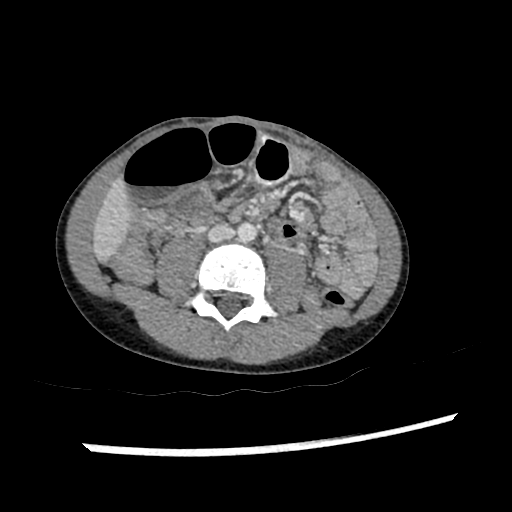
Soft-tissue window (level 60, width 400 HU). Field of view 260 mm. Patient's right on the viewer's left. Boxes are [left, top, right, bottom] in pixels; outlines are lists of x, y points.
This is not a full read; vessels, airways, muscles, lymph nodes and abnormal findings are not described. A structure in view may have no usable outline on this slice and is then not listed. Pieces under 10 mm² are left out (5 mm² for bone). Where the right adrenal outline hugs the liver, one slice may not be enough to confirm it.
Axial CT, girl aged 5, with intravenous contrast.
Anatomy:
[{"structure": "liver", "location": ["outline 119,176 121,177 125,189 129,211 129,225 125,238 116,252 107,261 101,262 96,257 93,247 92,238 94,226 102,204 110,188"]},
{"structure": "small intestine", "location": ["outline 228,121 247,122 282,140 313,150 334,162 345,173 369,213 378,240 377,274 363,296 352,299 316,275 314,258 323,252 342,252 344,243 339,236 323,229 320,219 325,208 319,197 323,187 309,175 293,176 277,185 264,187 256,183 248,165 216,167 209,174 211,188 218,196 239,194 245,197 248,204 242,219 238,223 214,223 202,240 175,237 155,253 152,251 136,205 128,198 122,175 124,163 138,146 166,130"]},
{"structure": "large intestine", "location": ["outline 130,202 137,212 141,229 154,258 154,278 149,286 139,286 128,283 105,264 115,255 128,236 131,226", "outline 274,215 282,219 289,219 293,221 305,232 306,236 303,239 290,244 281,242 272,234 266,226 266,222 269,218", "outline 308,286 312,286 316,289 320,289 325,286 332,286 347,296 354,303 354,306 352,308 321,307 316,309 305,309 302,306 301,299 305,289"]},
{"structure": "skeleton", "location": ["outline 230,244 248,248 260,258 265,275 263,298 275,315 264,314 257,322 241,320 226,329 214,317 201,316 191,302 201,293 204,300 213,305 227,321 253,303 254,298 248,293 228,289 204,289 199,282 199,270 206,255 215,248"]},
{"structure": "outer skin contour", "location": ["outline 229,114 246,115 291,128 327,146 377,185 401,222 409,259 401,299 382,329 346,357 312,369 260,375 166,363 130,351 101,334 82,315 64,285 56,257 56,232 67,200 85,176 123,146 126,140 157,122 178,116"]}]